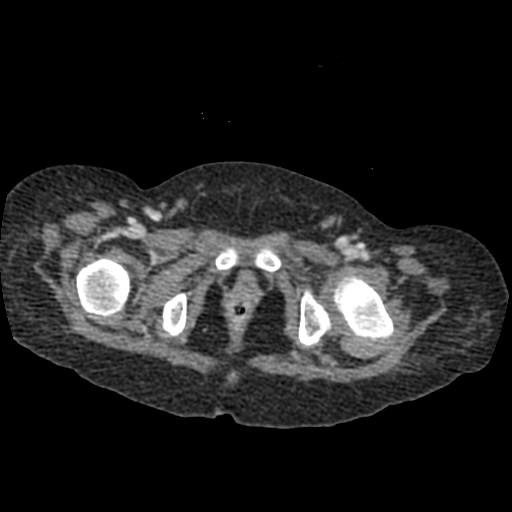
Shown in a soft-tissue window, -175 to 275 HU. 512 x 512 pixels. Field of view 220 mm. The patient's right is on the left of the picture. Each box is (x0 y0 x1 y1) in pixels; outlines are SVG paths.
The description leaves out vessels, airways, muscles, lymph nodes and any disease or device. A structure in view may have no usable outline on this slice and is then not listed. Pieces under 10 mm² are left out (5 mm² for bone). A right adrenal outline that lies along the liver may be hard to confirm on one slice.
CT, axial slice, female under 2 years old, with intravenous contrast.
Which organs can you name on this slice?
Right proximal femur, rectum and left proximal femur.
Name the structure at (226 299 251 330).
Rectum.
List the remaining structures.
Right proximal femur: (76 259 129 315)
Left proximal femur: (334 277 393 337)
Other bones: (163 294 186 335); (216 249 236 269); (256 250 280 271); (298 292 330 345)
Outer skin contour: outline M221 161L260 162L286 168L345 192L390 224L443 225L477 239L495 259L510 290L509 304L486 361L476 370L427 395L358 419L319 427L268 428L219 417L181 416L144 405L44 359L18 340L1 304L4 299L0 239L1 208L21 180L43 168L83 164L107 168L138 182L153 184L189 168Z